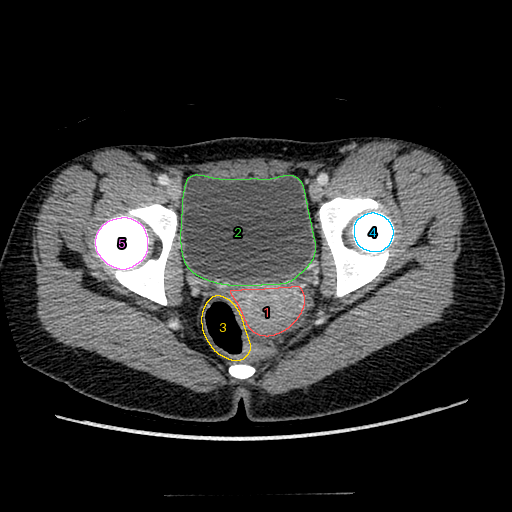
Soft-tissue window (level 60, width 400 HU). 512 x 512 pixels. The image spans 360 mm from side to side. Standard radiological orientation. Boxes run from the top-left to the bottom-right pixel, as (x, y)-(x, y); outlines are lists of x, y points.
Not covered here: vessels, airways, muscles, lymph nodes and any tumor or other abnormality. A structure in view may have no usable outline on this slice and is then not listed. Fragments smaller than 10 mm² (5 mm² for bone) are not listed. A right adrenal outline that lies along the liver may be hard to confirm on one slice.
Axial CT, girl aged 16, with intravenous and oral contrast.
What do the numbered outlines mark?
1: uterus with cervix
2: bladder
3: rectum
4: upper left femur
5: upper right femur
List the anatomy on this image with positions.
Bladder: outline (195, 174) (220, 179) (297, 177) (303, 185) (315, 241) (314, 256) (308, 266) (291, 281) (280, 284) (228, 285) (193, 273) (182, 256) (180, 230) (184, 186) (187, 178)
Rectum: (201, 295)-(250, 360)
Uterus with cervix: outline (291, 286) (299, 286) (303, 292) (304, 305) (301, 313) (288, 328) (268, 336) (259, 335) (248, 327) (230, 293) (230, 290)
Upper right femur: (95, 217)-(147, 269)
Upper left femur: (354, 212)-(393, 251)
Remaining bones: outline (152, 204) (159, 204) (171, 210) (176, 218) (175, 234) (164, 268) (163, 285) (167, 301) (165, 304) (158, 303) (132, 291) (123, 285) (115, 274) (118, 269) (126, 270) (139, 263) (142, 265) (149, 260) (156, 260) (160, 256) (163, 247) (160, 237) (143, 220) (138, 221) (127, 215) (132, 210); (229, 364)-(254, 378); outline (357, 197) (374, 200) (377, 203) (377, 210) (364, 213) (359, 217) (355, 215) (348, 220) (340, 235) (343, 245) (357, 252) (361, 248) (369, 252) (381, 252) (386, 249) (388, 257) (382, 270) (372, 280) (344, 295) (338, 295) (336, 293) (336, 267) (322, 229) (320, 208) (335, 198)
Body surface (skin): outline (238, 136) (302, 142) (377, 136) (420, 144) (447, 157) (471, 184) (501, 260) (505, 287) (495, 318) (478, 335) (385, 397) (342, 413) (287, 423) (260, 423) (241, 413) (219, 423) (188, 423) (127, 411) (82, 395) (30, 367) (20, 354) (1, 295) (0, 257) (16, 216) (36, 184) (61, 164) (98, 148) (122, 144) (181, 146)